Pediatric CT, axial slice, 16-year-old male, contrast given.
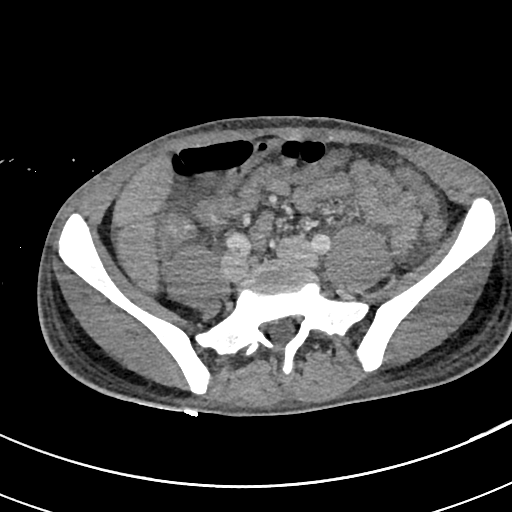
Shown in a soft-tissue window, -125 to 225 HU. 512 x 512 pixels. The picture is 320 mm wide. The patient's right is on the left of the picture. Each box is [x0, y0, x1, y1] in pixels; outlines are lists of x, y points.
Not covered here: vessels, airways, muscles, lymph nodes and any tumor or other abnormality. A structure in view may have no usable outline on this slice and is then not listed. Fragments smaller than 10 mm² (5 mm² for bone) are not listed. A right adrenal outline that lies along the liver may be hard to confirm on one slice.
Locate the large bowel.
Outline 166,212 174,212 187,216 191,219 197,228 197,235 183,241 175,249 171,256 166,261 163,261 159,255 158,226; outline 275,137 324,140 349,148 352,154 341,167 303,183 279,177 266,180 255,209 236,215 215,233 203,229 189,210 195,202 214,191 217,175 212,170 203,170 189,179 178,177 171,167 172,153 183,146; outline 398,165 406,166 418,173 430,184 437,194 445,223 445,229 442,236 433,243 429,243 422,235 422,225 427,217 427,214 421,208 414,193 400,183 392,173 394,167.
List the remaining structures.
Liver: outline 160,155 167,156 169,160 171,186 166,200 155,216 154,242 158,284 155,291 147,292 132,280 118,256 115,248 116,228 112,218 118,199 131,178 145,164
Gallbladder: [196, 172, 215, 187]
Small bowel: outline 264,209 271,210 274,213 274,221 271,233 267,239 265,250 262,253 257,253 250,243 249,231 251,226 257,221; outline 361,159 382,166 417,202 422,222 411,252 403,263 396,263 392,258 388,229 367,220 352,196 324,199 314,205 312,212 299,213 290,197 273,193 265,187 268,182 279,180 294,191 328,174 338,171 347,173 350,165
Bone: outline 73,214 79,215 87,226 98,257 120,292 140,309 170,323 187,336 192,349 209,374 203,393 191,390 177,361 146,325 88,283 62,259 59,254 59,239 66,222; outline 309,283 315,284 318,293 327,300 362,303 367,306 367,311 342,335 310,329 296,349 288,373 283,370 285,347 298,333 305,318 302,314 290,314 262,322 257,328 271,346 258,341 256,348 249,354 246,352 250,344 232,353 221,354 213,347 203,346 197,341 197,335 206,333 233,312 244,290 258,295 275,295 297,292; outline 479,198 490,203 494,214 495,228 491,238 438,282 400,320 386,344 381,363 375,369 366,371 357,350 377,310 424,278 442,261 457,239 474,201
Body surface (skin): outline 274,115 324,116 387,130 445,150 480,170 494,185 510,213 510,339 483,365 449,383 286,415 229,416 177,406 156,408 110,397 74,378 49,350 37,309 42,250 62,205 93,176 160,136 213,120